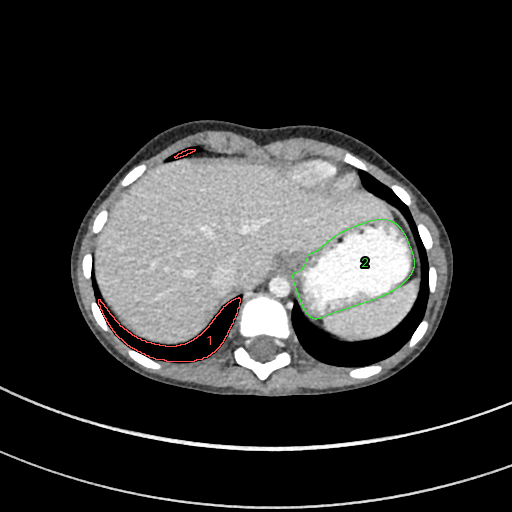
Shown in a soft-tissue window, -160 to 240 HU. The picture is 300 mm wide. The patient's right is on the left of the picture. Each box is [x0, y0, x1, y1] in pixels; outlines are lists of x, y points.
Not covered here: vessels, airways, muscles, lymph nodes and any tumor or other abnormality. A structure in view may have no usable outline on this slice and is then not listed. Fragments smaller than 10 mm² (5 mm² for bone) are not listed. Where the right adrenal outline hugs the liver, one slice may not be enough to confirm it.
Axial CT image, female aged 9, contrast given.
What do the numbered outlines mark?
1: right lung
2: stomach
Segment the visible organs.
The vertebral canal is at [249, 334, 275, 361]. Right lung: outline 238,297 240,302 237,313 223,342 207,357 194,361 155,359 130,347 112,330 98,304 98,299 100,299 119,324 138,338 155,344 175,346 184,344 199,335 223,306; [174, 149, 195, 158]; area 10.1 cm². The left lung is at outline 362,171 388,187 411,215 427,258 427,303 423,317 409,339 391,355 367,365 333,365 315,358 300,343 292,324 292,310 296,305 311,324 328,336 340,341 357,342 378,338 396,327 411,310 420,290 420,255 410,224 396,207 365,188 360,177; area 16.8 cm². Heart at [285, 158, 359, 194]; area 6.8 cm². Esophagus: [274, 251, 303, 271]; area 1.7 cm². Liver: outline 178,160 268,164 279,169 292,183 315,194 342,196 362,191 384,204 392,216 373,217 348,225 306,252 293,249 277,251 261,279 252,286 233,289 226,294 193,336 176,343 154,341 128,328 104,298 95,274 95,251 102,228 124,191 151,169; area 104.2 cm². The spleen is at outline 414,278 419,281 413,303 402,319 387,331 367,337 342,338 331,334 322,325 321,320 323,318 377,300 396,291; area 9.8 cm². The stomach is at outline 375,219 391,220 405,234 414,258 411,274 400,286 380,297 320,318 310,317 302,307 292,274 302,268 309,253 335,235; area 27.7 cm². Bone: [82, 254, 91, 278]; [91, 303, 107, 329]; [93, 211, 107, 232]; [122, 165, 145, 185]; [129, 351, 159, 369]; outline 239,348 242,348 254,361 262,364 270,362 276,356 282,353 286,353 289,356 290,360 289,363 286,365 273,370 264,379 260,379 251,369 239,364 236,361 235,351; [240, 296, 289, 337]; [344, 154, 366, 169]; [350, 366, 380, 378]; [392, 185, 410, 204]; [410, 321, 427, 346]; [418, 224, 432, 248]; [429, 267, 436, 291]. The body surface (skin) is at outline 199,120 218,120 255,128 311,125 336,130 378,153 426,199 449,239 452,277 435,331 408,363 381,381 349,391 318,395 223,395 151,379 121,362 103,345 87,323 72,283 71,257 78,229 109,181 150,140 174,126.